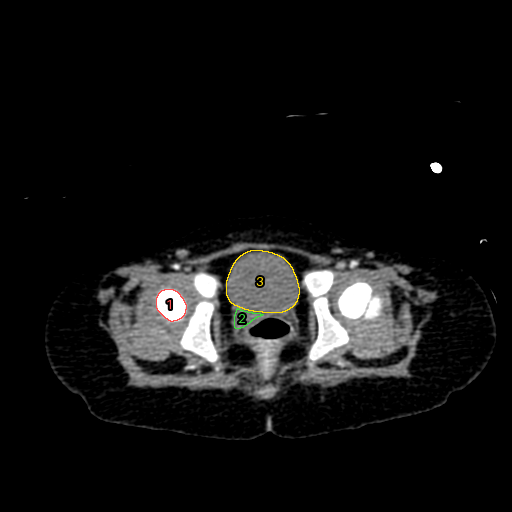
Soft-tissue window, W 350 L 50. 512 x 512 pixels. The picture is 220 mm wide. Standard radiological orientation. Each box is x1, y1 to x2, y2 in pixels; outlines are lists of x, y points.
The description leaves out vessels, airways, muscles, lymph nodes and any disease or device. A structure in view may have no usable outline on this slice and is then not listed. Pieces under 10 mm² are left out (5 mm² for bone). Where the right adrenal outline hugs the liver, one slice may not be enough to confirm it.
CT, axial slice, female under 2 years old, IV and oral contrast given.
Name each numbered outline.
1: head of the right femur
2: uterus with cervix
3: bladder
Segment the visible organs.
- Head of the right femur: outline [164, 289, 173, 289, 177, 291, 183, 298, 186, 304, 186, 309, 184, 315, 181, 318, 170, 321, 157, 310, 156, 297, 158, 293]
- Bladder: outline [250, 250, 272, 252, 283, 257, 290, 264, 299, 287, 297, 301, 292, 307, 282, 312, 262, 312, 244, 309, 229, 301, 226, 295, 226, 280, 230, 269, 240, 255]
- Uterus with cervix: x1=234 y1=308 x2=263 y2=328
- Rectum: outline [269, 314, 280, 316, 289, 321, 293, 326, 294, 335, 282, 351, 273, 377, 265, 381, 258, 375, 255, 359, 244, 344, 242, 334, 244, 329, 250, 324]
- Head of the left femur: outline [359, 282, 367, 283, 380, 298, 383, 305, 383, 311, 379, 315, 369, 319, 360, 320, 348, 318, 340, 312, 338, 307, 339, 296, 349, 286]
- Remaining bones: outline [201, 302, 210, 303, 213, 306, 208, 326, 209, 339, 217, 356, 213, 361, 190, 349, 186, 349, 181, 343, 184, 332, 196, 311, 196, 307]; x1=195 y1=274 x2=216 y2=297; x1=305 y1=271 x2=332 y2=296; outline [322, 297, 325, 298, 327, 301, 327, 309, 330, 315, 345, 330, 348, 340, 345, 343, 333, 347, 319, 357, 312, 359, 310, 357, 310, 353, 318, 339, 319, 334, 318, 317, 315, 311, 314, 302, 318, 298]
- Body surface (skin): outline [258, 215, 304, 220, 364, 246, 440, 258, 460, 266, 481, 286, 493, 313, 495, 339, 485, 366, 468, 385, 427, 411, 301, 438, 264, 436, 226, 440, 121, 425, 95, 415, 60, 382, 46, 355, 44, 330, 54, 299, 70, 280, 91, 268, 122, 262, 155, 250, 202, 226]